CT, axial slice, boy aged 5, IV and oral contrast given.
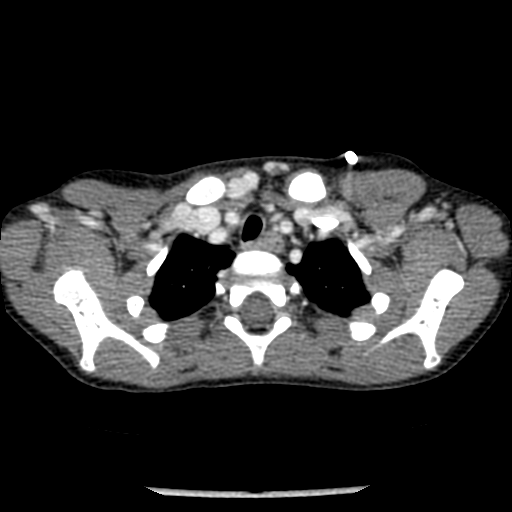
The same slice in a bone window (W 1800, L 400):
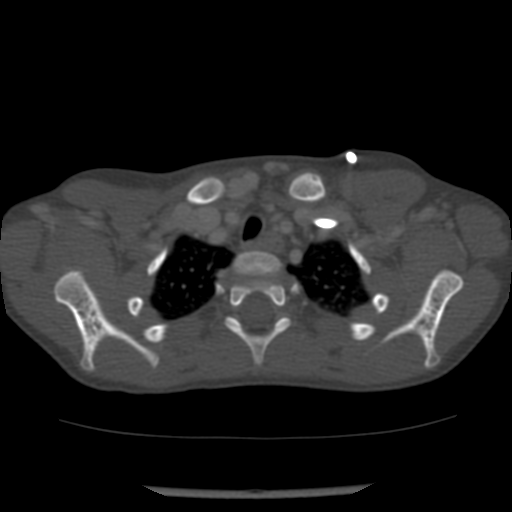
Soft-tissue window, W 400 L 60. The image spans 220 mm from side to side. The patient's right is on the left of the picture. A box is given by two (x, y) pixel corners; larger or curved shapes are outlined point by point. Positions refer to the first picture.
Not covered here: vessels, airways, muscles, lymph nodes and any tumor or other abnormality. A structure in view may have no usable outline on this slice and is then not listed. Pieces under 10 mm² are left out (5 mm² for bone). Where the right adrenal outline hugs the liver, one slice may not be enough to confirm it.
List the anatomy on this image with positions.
The right lung is at outline (182, 233) (224, 244) (233, 251) (234, 257) (230, 266) (220, 274) (215, 293) (204, 308) (191, 316) (166, 321) (158, 317) (149, 306) (147, 295) (173, 241). Esophagus: outline (270, 230) (273, 230) (278, 233) (285, 242) (286, 249) (284, 252) (274, 252) (267, 249) (242, 250) (241, 248) (244, 244) (259, 238). The vertebral canal is at (242, 294)-(272, 328). Left lung at outline (326, 240) (336, 240) (343, 246) (355, 262) (368, 295) (365, 302) (344, 314) (326, 310) (312, 301) (299, 281) (289, 271) (291, 266) (301, 261) (311, 244). The bone is at outline (71, 269) (81, 271) (84, 279) (95, 293) (105, 316) (114, 325) (158, 356) (158, 363) (155, 367) (132, 346) (111, 336) (103, 338) (98, 343) (93, 353) (94, 368) (92, 370) (85, 369) (80, 364) (83, 356) (80, 333) (72, 313) (65, 305) (55, 300) (53, 292) (58, 279); (127, 295)-(143, 317); (143, 323)-(167, 343); (146, 247)-(167, 275); (186, 176)-(223, 204); (217, 285)-(222, 291); outline (283, 315) (288, 317) (291, 323) (286, 329) (279, 333) (266, 346) (263, 353) (262, 361) (259, 364) (254, 362) (252, 352) (246, 343) (238, 335) (230, 330) (224, 323) (227, 316) (235, 317) (247, 334) (251, 336) (264, 336) (273, 329) (276, 321); outline (255, 280) (267, 282) (268, 281) (275, 284) (280, 284) (284, 289) (286, 297) (285, 303) (282, 306) (277, 306) (262, 291) (254, 290) (247, 294) (239, 305) (234, 307) (229, 301) (230, 288) (235, 284) (247, 285); (233, 250)-(281, 275); (288, 172)-(325, 202); (292, 285)-(297, 291); (348, 242)-(371, 274); (350, 321)-(375, 340); (372, 292)-(389, 313); outline (444, 269) (459, 275) (464, 283) (462, 288) (452, 296) (445, 306) (435, 335) (434, 348) (439, 360) (431, 367) (426, 367) (424, 365) (426, 351) (421, 338) (416, 333) (406, 332) (383, 343) (381, 341) (389, 332) (405, 323) (416, 313) (431, 280) (438, 272). The body surface (skin) is at outline (358, 150) (401, 156) (433, 176) (489, 200) (510, 218) (510, 298) (473, 348) (453, 367) (435, 378) (405, 387) (371, 391) (293, 385) (242, 385) (157, 393) (102, 389) (88, 385) (67, 372) (15, 322) (1, 302) (1, 218) (18, 204) (78, 174) (99, 169) (167, 172) (241, 157) (321, 157).